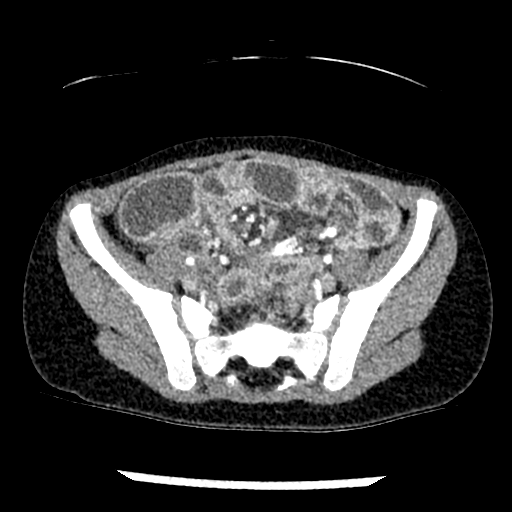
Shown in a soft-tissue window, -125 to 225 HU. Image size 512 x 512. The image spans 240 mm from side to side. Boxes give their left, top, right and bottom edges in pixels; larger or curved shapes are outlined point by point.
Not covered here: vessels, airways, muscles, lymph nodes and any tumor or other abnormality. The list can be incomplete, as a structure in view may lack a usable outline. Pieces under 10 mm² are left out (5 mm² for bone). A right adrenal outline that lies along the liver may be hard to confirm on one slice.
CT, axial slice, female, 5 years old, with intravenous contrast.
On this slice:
[{"structure": "small intestine", "location": ["outline (243, 159) (270, 160) (367, 180) (384, 191) (397, 206) (401, 215) (399, 230) (388, 243) (369, 248) (342, 248) (317, 239) (316, 250) (321, 262) (316, 269) (299, 267) (257, 299) (232, 306) (211, 293) (195, 255) (174, 249) (141, 248) (120, 229) (118, 205) (123, 195) (138, 182) (166, 172) (200, 174) (217, 164)"]},
{"structure": "large intestine", "location": ["left=283, top=268, right=310, bottom=317"]},
{"structure": "bones", "location": ["outline (82, 203) (90, 205) (96, 233) (116, 263) (142, 285) (171, 297) (177, 325) (188, 341) (192, 357) (191, 368) (195, 382) (189, 389) (177, 388) (170, 382) (160, 347) (140, 307) (83, 245) (69, 214) (75, 206)", "outline (334, 296) (339, 299) (338, 312) (330, 325) (321, 332) (326, 338) (327, 349) (312, 379) (289, 355) (279, 355) (268, 366) (257, 366) (249, 363) (242, 355) (234, 354) (227, 358) (214, 375) (209, 375) (202, 369) (194, 352) (198, 340) (186, 327) (181, 314) (182, 300) (195, 301) (214, 318) (208, 324) (208, 335) (217, 338) (233, 335) (255, 323) (268, 324) (292, 334) (304, 334) (311, 330) (315, 307)", "left=227, top=376, right=235, bottom=384", "left=278, top=376, right=295, bottom=390", "outline (419, 199) (431, 200) (437, 206) (425, 247) (377, 307) (360, 344) (351, 378) (339, 389) (331, 390) (325, 386) (324, 376) (328, 369) (332, 337) (349, 301) (348, 295) (378, 282) (395, 265) (413, 233)"]},
{"structure": "skin surface", "location": ["outline (250, 135) (293, 136) (329, 144) (374, 162) (429, 178) (456, 199) (471, 222) (485, 256) (491, 286) (492, 324) (480, 369) (454, 399) (432, 411) (342, 431) (213, 429) (178, 425) (96, 407) (52, 386) (38, 372) (24, 334) (23, 290) (34, 241) (55, 201) (81, 181) (117, 170) (169, 146) (198, 138)"]}]